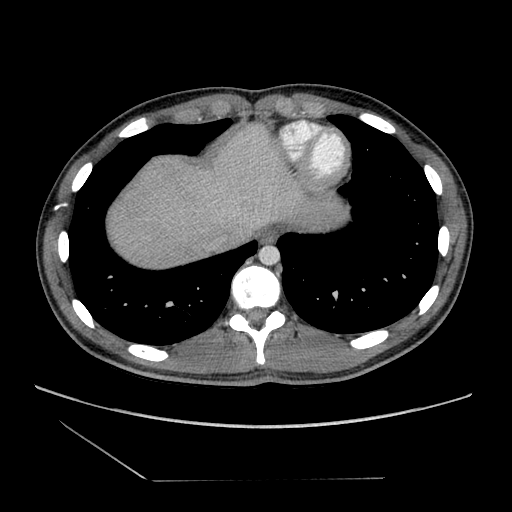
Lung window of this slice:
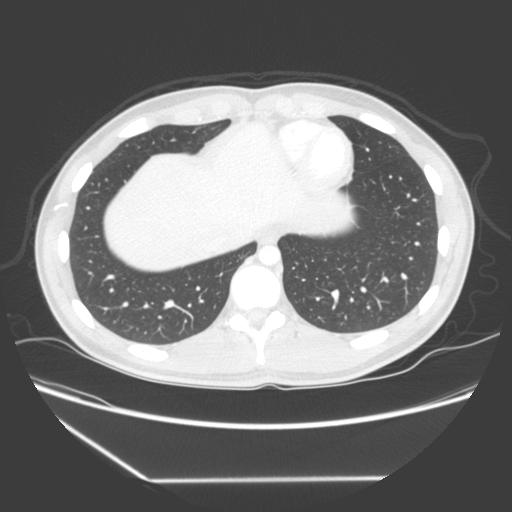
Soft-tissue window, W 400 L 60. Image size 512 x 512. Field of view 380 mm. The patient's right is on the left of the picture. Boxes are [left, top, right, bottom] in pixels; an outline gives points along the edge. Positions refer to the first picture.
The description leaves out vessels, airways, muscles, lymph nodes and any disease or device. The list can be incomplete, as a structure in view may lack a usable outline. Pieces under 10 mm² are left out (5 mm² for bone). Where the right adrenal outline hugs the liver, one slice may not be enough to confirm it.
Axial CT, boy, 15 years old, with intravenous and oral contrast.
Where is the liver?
Outline 255,122 265,126 287,170 310,198 317,203 337,198 349,207 349,217 343,224 309,231 293,224 277,223 257,230 229,249 163,269 136,266 118,253 109,234 110,209 150,162 170,157 207,169 235,133.
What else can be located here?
- Vertebral canal: outline 253,307 261,307 265,310 266,314 263,322 255,324 248,320 247,311
- Right lung: outline 226,119 230,123 196,153 152,155 109,202 103,216 103,232 108,247 118,258 129,266 148,272 180,268 251,242 257,244 255,252 246,257 231,276 225,304 202,331 159,345 121,337 93,317 74,285 68,233 78,192 94,167 128,138 161,124 192,126 with a hole 169,299 179,307 165,308 163,304
- Left lung: outline 338,114 355,118 388,134 407,151 423,171 433,191 437,216 437,259 428,289 416,305 398,319 382,327 353,333 322,329 296,312 284,292 284,267 278,248 280,237 286,234 327,236 343,232 354,223 354,206 340,189 352,178 354,155 350,140 330,120 331,116 with a hole 335,289 339,294 336,302 331,296
- Heart: outline 300,119 337,128 350,145 351,156 347,172 326,191 309,191 278,146 277,131 283,125
- Esophagus: outline 270,228 274,229 276,232 275,241 269,244 261,243 260,234 264,230
- Bone: outline 62,232 64,232 67,235 68,241 68,254 64,261 61,260 58,252 58,239; outline 88,163 91,164 91,170 89,174 82,185 78,189 73,190 72,182 74,178 79,170; outline 74,300 80,302 87,310 91,316 93,324 92,327 84,323 77,315 72,305 72,302; outline 141,118 145,120 145,124 147,126 146,129 129,136 120,136 119,134 124,128 132,122; outline 135,344 155,348 157,350 165,352 167,356 159,361 152,361 138,357 129,351 130,346; outline 274,311 278,311 283,315 284,322 279,327 271,330 267,335 263,346 264,362 261,364 258,363 256,360 257,350 253,338 247,332 235,330 229,324 229,321 234,315 239,314 246,320 248,323 247,324 252,329 259,331 265,326 266,319; outline 253,265 270,271 278,281 279,294 272,305 267,307 254,306 251,308 246,308 234,295 234,278 244,268; outline 379,330 384,330 387,333 387,336 383,341 378,344 360,349 355,348 351,344 352,340 357,339 368,333; outline 363,114 371,114 381,118 390,124 394,130 389,133 367,123 361,118; outline 433,286 437,286 438,288 436,298 433,303 421,314 419,306 420,301; outline 427,165 432,168 439,176 442,185 441,193 437,193 432,188 424,170 425,166; outline 442,227 445,227 449,233 448,249 445,255 443,255 438,249 438,234
- Body surface (skin): outline 285,84 323,84 371,96 419,128 450,160 469,198 473,235 461,287 445,318 426,339 396,359 351,379 307,385 305,388 279,383 243,389 166,383 126,373 89,354 65,331 52,311 36,261 36,235 42,209 66,163 102,127 147,100 196,88 227,86 254,91